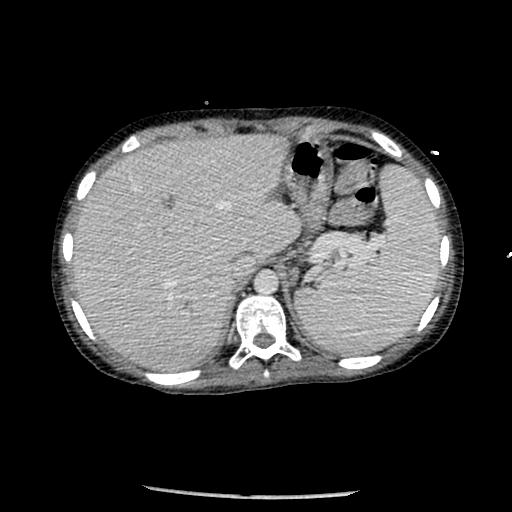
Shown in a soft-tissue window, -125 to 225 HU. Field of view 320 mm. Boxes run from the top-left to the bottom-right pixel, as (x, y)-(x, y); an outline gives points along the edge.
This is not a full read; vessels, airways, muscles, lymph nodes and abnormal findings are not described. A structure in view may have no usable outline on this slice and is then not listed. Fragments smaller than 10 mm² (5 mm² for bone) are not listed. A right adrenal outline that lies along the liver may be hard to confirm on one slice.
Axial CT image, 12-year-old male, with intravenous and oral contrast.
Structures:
The liver is at outline (223, 135) (282, 135) (288, 138) (279, 179) (271, 195) (298, 215) (301, 231) (294, 241) (270, 256) (257, 259) (247, 252) (234, 259) (231, 266) (234, 286) (219, 338) (208, 355) (173, 371) (141, 367) (117, 352) (97, 333) (81, 306) (72, 269) (80, 212) (99, 177) (128, 154) (153, 145). Spinal canal at (252, 332)-(275, 348). The stomach is at outline (303, 137) (320, 138) (327, 146) (333, 161) (333, 184) (325, 219) (314, 234) (303, 239) (304, 216) (294, 203) (284, 177) (290, 151) (295, 142). Spleen: outline (392, 162) (413, 173) (425, 188) (439, 231) (437, 282) (419, 319) (396, 342) (363, 355) (335, 355) (323, 349) (305, 330) (294, 309) (293, 295) (296, 289) (335, 272) (362, 268) (381, 249) (388, 218) (380, 195) (379, 175) (382, 168). The large intestine is at outline (342, 142) (363, 144) (375, 150) (378, 155) (376, 189) (379, 206) (375, 219) (370, 223) (349, 226) (332, 226) (328, 223) (330, 209) (336, 201) (334, 192) (340, 172) (340, 166) (333, 150). Bones: (63, 234)-(72, 260); outline (73, 301) (76, 302) (81, 308) (89, 324) (93, 338) (91, 338) (84, 331) (78, 321) (73, 310); outline (92, 172) (94, 173) (95, 178) (87, 193) (80, 199) (77, 196) (79, 185) (86, 175); (123, 136)-(139, 151); (147, 371)-(199, 384); outline (252, 296) (272, 298) (279, 304) (285, 323) (285, 341) (298, 351) (299, 359) (295, 360) (284, 353) (277, 352) (268, 358) (251, 355) (236, 368) (230, 364) (230, 360) (240, 348) (242, 342) (236, 324) (238, 308) (245, 299) with a hole (262, 325) (276, 340) (264, 349) (259, 348) (252, 342) (253, 337) (261, 330); (340, 356)-(380, 369); outline (374, 133) (380, 134) (393, 142) (397, 146) (401, 154) (399, 156) (396, 156) (387, 151) (374, 138); outline (435, 298) (437, 298) (438, 301) (433, 315) (428, 322) (419, 330) (418, 327) (420, 325) (421, 318) (427, 307); (425, 179)-(439, 206); (439, 236)-(449, 264). Skin surface: outline (290, 106) (341, 106) (368, 112) (391, 124) (432, 160) (453, 198) (463, 238) (461, 290) (453, 318) (442, 337) (402, 367) (365, 379) (302, 383) (221, 395) (165, 393) (121, 381) (96, 368) (75, 346) (64, 326) (54, 298) (50, 273) (56, 219) (78, 171) (114, 133) (146, 116) (202, 107).